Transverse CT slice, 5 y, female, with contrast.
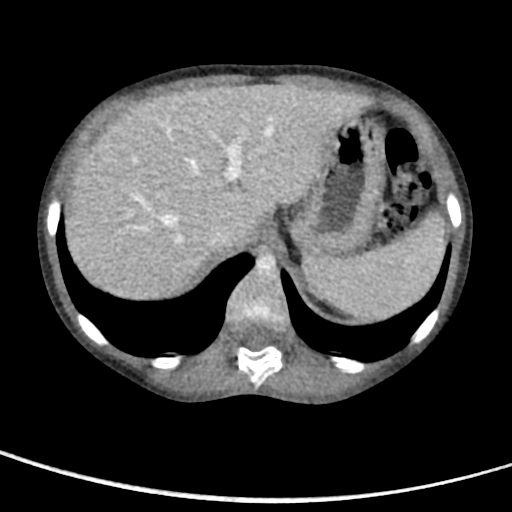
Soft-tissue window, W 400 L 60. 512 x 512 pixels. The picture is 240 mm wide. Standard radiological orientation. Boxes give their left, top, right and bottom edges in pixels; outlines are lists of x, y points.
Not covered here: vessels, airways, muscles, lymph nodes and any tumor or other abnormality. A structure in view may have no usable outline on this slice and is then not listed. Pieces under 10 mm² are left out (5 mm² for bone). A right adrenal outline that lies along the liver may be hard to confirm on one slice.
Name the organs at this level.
Spinal canal, right lung, left lung, liver, spleen, stomach and large intestine.
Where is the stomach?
Outline (361, 113) (372, 115) (381, 130) (381, 183) (369, 236) (363, 247) (351, 255) (308, 251) (294, 236) (294, 222) (312, 193) (324, 151) (333, 133) (346, 119); 19.3 cm².
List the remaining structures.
Spinal canal: left=240, top=327, right=275, bottom=350
Right lung: outline (60, 230) (65, 249) (79, 275) (94, 290) (126, 302) (171, 302) (191, 294) (221, 266) (246, 257) (251, 262) (231, 282) (219, 328) (208, 341) (186, 352) (158, 351) (139, 355) (107, 337) (72, 300) (58, 252); 18.8 cm²
Left lung: outline (446, 261) (445, 278) (435, 305) (401, 345) (388, 353) (368, 359) (359, 359) (352, 353) (337, 349) (318, 349) (309, 343) (294, 325) (282, 282) (285, 273) (305, 307) (325, 322) (346, 328) (364, 328) (391, 320) (419, 304) (433, 288); 10.2 cm²
Liver: outline (240, 85) (324, 88) (376, 99) (344, 117) (333, 128) (323, 146) (310, 186) (299, 200) (275, 205) (251, 237) (212, 257) (179, 293) (158, 298) (131, 298) (88, 282) (68, 246) (65, 196) (74, 167) (89, 143) (121, 112) (147, 98) (190, 89); 91.0 cm²
Spleen: outline (433, 209) (441, 209) (444, 213) (445, 248) (432, 284) (413, 303) (381, 319) (366, 321) (349, 315) (310, 288) (302, 268) (302, 256) (345, 258) (369, 252) (404, 234); 19.4 cm²
Large intestine: outline (392, 125) (405, 125) (411, 130) (425, 155) (434, 186) (421, 216) (401, 232) (391, 236) (381, 231) (377, 219) (387, 188) (384, 132); 9.6 cm²
Bones: left=47, top=202, right=59, bottom=234; left=78, top=315, right=106, bottom=343; left=153, top=358, right=178, bottom=368; left=238, top=347, right=281, bottom=385; left=245, top=305, right=268, bottom=317; left=333, top=357, right=363, bottom=372; left=414, top=311, right=437, bottom=341; left=447, top=195, right=461, bottom=226
Skin surface: outline (216, 63) (316, 64) (360, 72) (387, 82) (410, 96) (428, 113) (459, 161) (471, 203) (472, 238) (457, 303) (439, 337) (418, 360) (366, 393) (326, 405) (296, 404) (255, 396) (196, 403) (171, 400) (133, 383) (89, 353) (68, 330) (52, 301) (39, 254) (38, 206) (48, 168) (67, 134) (91, 107) (127, 84) (166, 70)